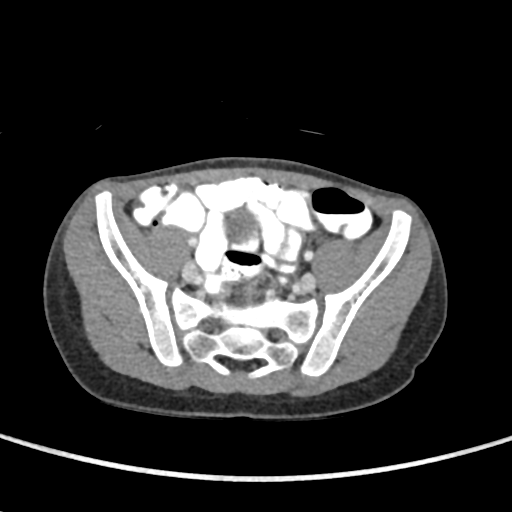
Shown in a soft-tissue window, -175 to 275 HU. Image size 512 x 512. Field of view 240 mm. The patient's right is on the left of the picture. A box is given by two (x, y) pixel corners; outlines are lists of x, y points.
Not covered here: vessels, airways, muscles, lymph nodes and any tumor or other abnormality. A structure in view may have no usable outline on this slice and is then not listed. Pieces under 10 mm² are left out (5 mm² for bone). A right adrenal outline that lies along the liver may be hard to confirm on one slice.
CT, axial slice, girl aged 4, contrast given.
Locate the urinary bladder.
At (224, 208)-(255, 242).
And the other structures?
- Large intestine: outline (161, 183) (180, 184) (195, 194) (204, 209) (204, 222) (198, 232) (188, 233) (170, 226) (144, 227) (135, 219) (133, 207) (138, 196) (148, 187); outline (229, 248) (259, 253) (262, 257) (264, 267) (252, 278) (233, 283) (228, 289) (228, 296) (225, 299) (217, 300) (210, 296) (204, 289) (204, 278) (207, 274) (215, 272) (220, 267) (224, 254); (276, 226)-(303, 285); (309, 185)-(372, 240)
- Small intestine: outline (244, 175) (264, 177) (307, 191) (314, 228) (307, 231) (287, 224) (283, 245) (272, 269) (266, 265) (260, 251) (229, 246) (215, 270) (204, 270) (196, 261) (195, 250) (206, 223) (206, 210) (194, 189) (201, 183) (222, 182) with a hole (241, 206) (254, 211) (257, 226) (249, 241) (237, 244) (225, 235) (222, 217) (226, 211)
- Skeleton: outline (106, 191) (111, 195) (111, 210) (115, 223) (131, 254) (149, 274) (167, 283) (165, 302) (181, 358) (178, 365) (166, 365) (158, 358) (150, 342) (138, 300) (102, 245) (98, 230) (96, 196); outline (176, 288) (218, 309) (223, 305) (244, 309) (274, 299) (296, 304) (314, 300) (317, 305) (315, 326) (311, 336) (301, 343) (292, 341) (280, 327) (259, 328) (270, 343) (291, 343) (297, 351) (295, 357) (280, 369) (252, 377) (253, 372) (268, 364) (265, 358) (238, 359) (217, 353) (213, 359) (227, 370) (228, 373) (223, 374) (204, 361) (193, 361) (184, 347) (184, 337) (194, 329) (216, 336) (233, 325) (221, 316) (211, 314) (194, 327) (182, 329) (176, 321) (172, 304); outline (396, 210) (406, 213) (411, 218) (407, 242) (400, 258) (361, 303) (327, 369) (319, 375) (304, 373) (302, 366) (322, 325) (326, 295) (345, 290) (370, 266) (388, 236)
- Outer skin contour: outline (231, 156) (277, 158) (308, 164) (342, 178) (400, 194) (423, 213) (433, 230) (443, 260) (447, 284) (446, 316) (430, 352) (397, 393) (352, 413) (325, 419) (197, 419) (109, 405) (89, 394) (70, 373) (54, 343) (43, 306) (43, 278) (48, 252) (70, 206) (88, 187) (105, 178)